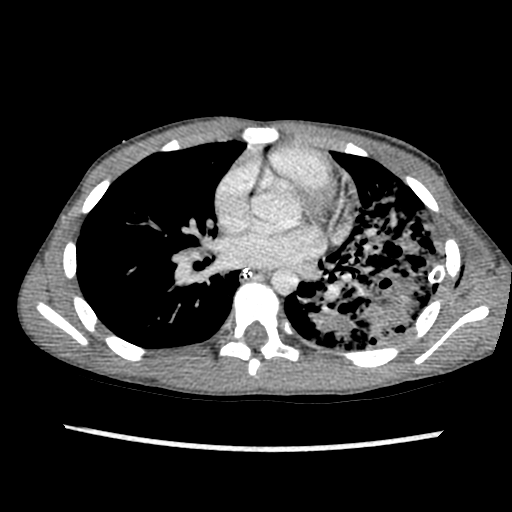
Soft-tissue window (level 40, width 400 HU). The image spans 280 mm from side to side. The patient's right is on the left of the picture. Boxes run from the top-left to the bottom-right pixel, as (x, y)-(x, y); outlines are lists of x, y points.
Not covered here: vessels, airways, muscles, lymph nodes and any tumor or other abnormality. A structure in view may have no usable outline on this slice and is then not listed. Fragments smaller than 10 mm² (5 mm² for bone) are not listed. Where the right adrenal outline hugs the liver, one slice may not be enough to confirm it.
CT, axial slice, 7 y, male, IV contrast given.
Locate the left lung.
Outline (334, 150) (372, 156) (381, 161) (405, 182) (432, 218) (436, 255) (430, 263) (427, 279) (436, 285) (435, 293) (419, 309) (412, 297) (413, 286) (403, 280) (395, 282) (367, 309) (365, 314) (375, 342) (360, 350) (327, 349) (303, 339) (293, 330) (282, 310) (283, 298) (299, 282) (318, 276) (319, 259) (345, 238) (352, 225) (355, 190) (349, 176) (332, 159) (330, 152); about 48.8 cm² on this slice.
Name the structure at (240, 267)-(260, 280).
Esophagus.
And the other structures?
- Right lung: outline (229, 140) (242, 142) (245, 147) (215, 188) (215, 217) (205, 221) (204, 233) (199, 231) (192, 217) (181, 231) (194, 236) (197, 245) (181, 249) (171, 256) (175, 264) (173, 279) (177, 286) (204, 282) (208, 285) (216, 274) (223, 276) (238, 271) (239, 284) (227, 317) (212, 336) (188, 345) (145, 348) (123, 339) (98, 318) (78, 283) (76, 242) (84, 219) (111, 183) (147, 156); (194, 259)-(209, 269); (208, 230)-(215, 235); about 68.9 cm² on this slice
- Heart: outline (278, 143) (298, 144) (322, 154) (334, 167) (344, 195) (343, 218) (330, 246) (318, 258) (291, 266) (265, 265) (245, 257) (226, 241) (216, 218) (218, 187) (229, 168) (250, 150); about 38.4 cm² on this slice
- Spinal canal: (244, 325)-(266, 347)
- Skeleton: outline (40, 303) (46, 305) (61, 316) (85, 338) (86, 343) (81, 344) (66, 331) (46, 318) (37, 308); (63, 243)-(75, 277); outline (77, 297) (82, 299) (90, 307) (95, 315) (96, 319) (92, 330) (86, 328) (75, 310) (74, 300); outline (104, 181) (107, 181) (108, 185) (101, 197) (88, 211) (82, 211) (83, 203) (90, 192) (97, 185); (107, 337)-(142, 360); (163, 140)-(179, 150); (220, 342)-(250, 360); outline (253, 282) (269, 288) (275, 295) (278, 302) (275, 314) (277, 322) (275, 328) (279, 340) (285, 346) (293, 348) (298, 352) (296, 360) (282, 356) (272, 356) (270, 358) (265, 356) (261, 349) (269, 338) (265, 327) (257, 319) (250, 323) (239, 337) (234, 334) (237, 325) (235, 297) (244, 284); (244, 128)-(277, 144); (248, 359)-(260, 375); (345, 143)-(366, 155); (348, 348)-(396, 367); outline (408, 177) (417, 180) (431, 194) (437, 204) (437, 210) (434, 210) (426, 205) (416, 194) (407, 182); outline (480, 306) (485, 306) (488, 309) (487, 315) (482, 319) (465, 322) (456, 328) (423, 361) (419, 363) (415, 362) (415, 360) (418, 357) (425, 353) (437, 342) (462, 316); outline (436, 301) (439, 303) (439, 310) (436, 318) (429, 329) (422, 336) (419, 336) (416, 324) (417, 320) (421, 313) (429, 305); (445, 240)-(460, 275)
- Outer skin contour: outline (211, 116) (293, 119) (352, 126) (403, 140) (433, 159) (466, 208) (510, 258) (510, 301) (490, 352) (480, 360) (444, 375) (360, 394) (207, 396) (110, 379) (64, 363) (35, 345) (18, 317) (20, 286) (40, 246) (90, 166) (106, 151) (133, 136) (172, 122)